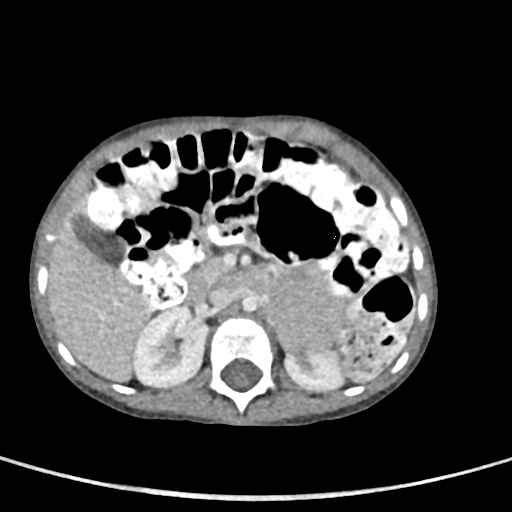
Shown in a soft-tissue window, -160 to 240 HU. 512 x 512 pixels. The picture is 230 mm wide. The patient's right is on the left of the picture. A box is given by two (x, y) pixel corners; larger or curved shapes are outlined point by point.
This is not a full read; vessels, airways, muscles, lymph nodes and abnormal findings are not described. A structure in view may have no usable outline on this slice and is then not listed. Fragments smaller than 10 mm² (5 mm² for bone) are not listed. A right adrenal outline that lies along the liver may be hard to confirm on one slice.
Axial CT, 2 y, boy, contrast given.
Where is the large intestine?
Outline (220, 127) (279, 132) (319, 144) (344, 161) (383, 196) (409, 250) (406, 273) (415, 291) (417, 307) (403, 349) (373, 380) (356, 383) (344, 373) (335, 342) (348, 320) (350, 300) (331, 291) (328, 271) (310, 262) (281, 263) (256, 243) (258, 176) (253, 170) (231, 167) (193, 172) (182, 170) (175, 176) (173, 187) (164, 189) (146, 212) (124, 218) (117, 227) (102, 227) (89, 217) (86, 207) (88, 183) (101, 165) (148, 140); outline (155, 228) (167, 230) (179, 241) (188, 240) (193, 249) (193, 264) (187, 275) (183, 299) (175, 305) (160, 310) (154, 309) (119, 273) (128, 248) (139, 244) (146, 234); about 73.1 cm² on this slice.
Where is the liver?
Outline (67, 220) (82, 248) (99, 264) (117, 274) (151, 309) (133, 344) (132, 375) (125, 382) (104, 377) (81, 363) (54, 325) (48, 297) (49, 269); about 19.3 cm² on this slice.
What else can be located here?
Spinal canal: (222, 359)-(260, 391)
Gallbladder: outline (74, 209) (80, 209) (97, 226) (117, 234) (124, 241) (126, 252) (117, 271) (95, 259) (76, 238) (70, 223) (70, 212); about 3.7 cm² on this slice
Pancreas: (199, 256)-(234, 276)
Duodenum: outline (247, 267) (254, 268) (257, 273) (257, 277) (252, 284) (233, 288) (224, 285) (218, 285) (201, 300) (192, 303) (187, 302) (187, 292) (189, 286) (188, 278) (195, 269) (197, 269) (203, 276) (210, 278) (233, 270); about 2.7 cm² on this slice
Small intestine: outline (225, 169) (248, 170) (256, 175) (253, 220) (256, 246) (280, 264) (313, 264) (325, 270) (330, 293) (348, 301) (346, 319) (334, 337) (332, 348) (284, 350) (278, 336) (262, 317) (268, 296) (253, 289) (259, 278) (258, 264) (262, 259) (248, 246) (228, 247) (196, 263) (192, 241) (177, 238) (163, 226) (150, 228) (139, 242) (129, 244) (116, 231) (125, 219) (146, 214) (164, 191) (176, 186) (176, 178) (181, 172); about 28.4 cm² on this slice
Left adrenal gland: (270, 331)-(283, 352)
Right kidney: outline (178, 305) (186, 306) (192, 317) (208, 327) (201, 365) (191, 378) (181, 384) (166, 388) (146, 386) (134, 373) (134, 345) (143, 328) (155, 315); about 9.6 cm² on this slice
Left kidney: (284, 351)-(345, 392); about 3.9 cm² on this slice
Skeleton: (38, 269)-(47, 290); (59, 345)-(72, 362); (115, 385)-(131, 393); outline (230, 319) (246, 319) (257, 324) (267, 337) (271, 353) (269, 368) (271, 384) (263, 392) (250, 399) (242, 409) (229, 396) (217, 391) (212, 386) (212, 342) (220, 326) with a hole (235, 357) (245, 357) (251, 360) (263, 373) (258, 383) (246, 392) (232, 390) (219, 377) (221, 369); (347, 387)-(361, 395); (391, 198)-(406, 223); (394, 354)-(407, 370); (413, 249)-(422, 267); (418, 296)-(427, 317)
Outer skin contour: outline (271, 113) (312, 116) (346, 131) (379, 158) (411, 199) (427, 235) (437, 284) (434, 324) (418, 363) (394, 390) (373, 405) (352, 415) (304, 425) (225, 426) (143, 419) (122, 413) (89, 396) (66, 377) (50, 356) (36, 327) (30, 302) (32, 245) (40, 219) (55, 191) (89, 151) (109, 136) (134, 124) (178, 115)